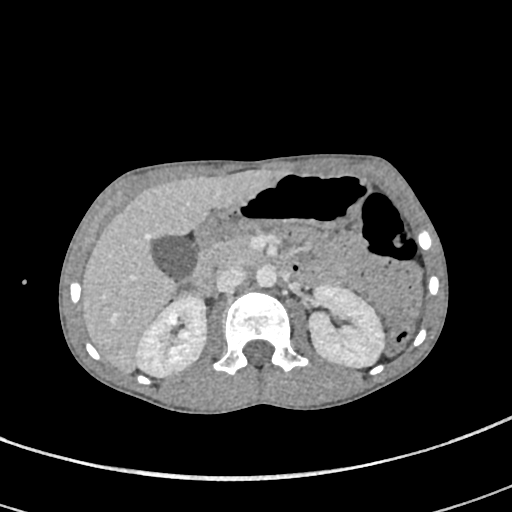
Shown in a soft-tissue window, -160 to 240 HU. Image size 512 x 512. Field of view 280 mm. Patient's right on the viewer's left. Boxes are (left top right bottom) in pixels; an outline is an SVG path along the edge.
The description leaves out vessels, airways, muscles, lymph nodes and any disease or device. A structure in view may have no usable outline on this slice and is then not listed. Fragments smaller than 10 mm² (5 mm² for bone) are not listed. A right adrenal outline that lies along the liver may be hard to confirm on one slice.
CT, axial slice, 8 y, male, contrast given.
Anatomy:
Liver: outline M253 169H276L281 173L243 198L211 210L186 233L161 234L150 240L149 258L173 287L168 300L139 336L133 370L126 373L113 366L92 341L82 311L84 269L105 226L137 194L155 184Z
Right kidney: outline M187 297H199L205 304L206 341L201 353L192 364L165 377L158 378L147 374L136 364V352L142 335L155 317L171 302Z
Gallbladder: (150 235 197 283)
Duodenum: outline M200 245L205 246L203 253V273L215 280L217 295H188L177 297L176 293L178 287L181 284L190 281L194 277L198 262Z
Stomach: outline M289 172L358 174L371 187L353 218L337 230L282 222L241 231L206 244L194 238L195 230L211 214L241 202Z
Pancreas: outline M248 231L251 232L248 237V245L254 250L262 249L267 256L265 262L255 268H247L233 264L227 265L217 270L213 276L207 274L205 271V254L207 247L214 242Z
Spinal canal: (244 339 271 365)
Small intestine: outline M280 224H302L328 232L351 228L357 232L367 254L399 263L417 262L424 270V293L418 319L414 320L401 305L388 307L380 317L367 299L344 285L301 286L284 269L276 266L282 239L270 230Z
Left kidney: outline M324 285L340 286L352 291L365 300L377 314L383 328L384 346L372 365L347 367L324 359L316 352L308 326V318L312 312H326L336 329L352 324L346 319L334 317L329 308L317 302L312 291L315 287Z
Large intestine: outline M374 190L387 194L401 212L418 245V256L414 260L397 261L389 257L371 254L365 249L359 232V213L362 202Z; (384 307 416 357)
Bones: (70 284 79 301); (87 345 98 358); (139 376 147 383); outline M251 292L266 294L283 307L289 324L290 346L306 360L304 365L285 370L272 361L274 346L265 339L255 338L248 340L242 348L246 359L242 367L229 373L214 366L228 350L226 340L228 310L237 299Z; (372 366 381 373); (415 331 425 344); (419 232 430 248); (430 277 437 293)
Skin surface: outline M306 154H366L381 158L405 179L427 213L443 249L448 293L441 330L420 363L392 383L334 407L287 409L261 404L226 413L196 415L165 409L109 387L76 360L60 321V274L80 221L111 182L131 170L154 164L186 160L260 161Z